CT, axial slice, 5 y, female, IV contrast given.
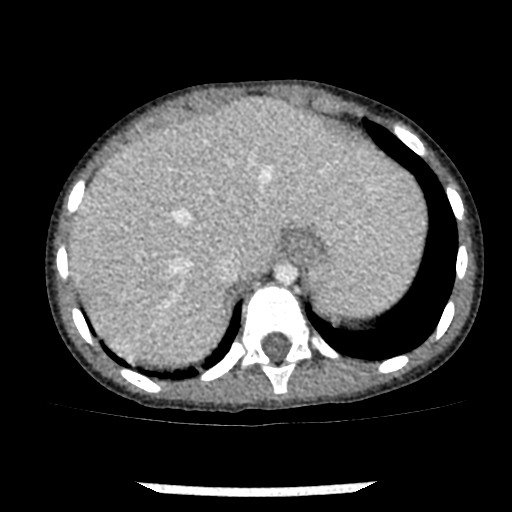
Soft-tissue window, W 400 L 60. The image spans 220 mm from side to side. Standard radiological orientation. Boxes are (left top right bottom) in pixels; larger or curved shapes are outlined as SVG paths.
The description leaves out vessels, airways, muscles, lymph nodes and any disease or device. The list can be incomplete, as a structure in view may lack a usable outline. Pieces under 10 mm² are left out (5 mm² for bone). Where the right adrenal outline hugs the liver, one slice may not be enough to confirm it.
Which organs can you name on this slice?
Vertebral canal, right lung, left lung, esophagus, liver and spleen.
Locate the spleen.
Outline M416 233H422L425 239L421 256L409 284L395 303L380 312L361 317L327 314L318 309V288L336 264Z; area 10.7 cm².
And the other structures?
- Vertebral canal: outline M273 332L282 333L289 342V349L287 353L279 360H273L266 354L262 348L263 338L266 335Z
- Right lung: outline M237 309L239 314V321L237 330L231 340L229 348L221 358L210 363L209 362L213 358L214 353L220 350V346L228 333L234 317V313Z
- Left lung: outline M367 122L384 128L425 163L449 203L457 233L453 282L437 322L418 345L378 359L357 357L334 348L309 317L311 313L334 330L345 332H375L385 328L407 309L406 299L416 284L426 257L430 208L424 189L405 165L376 142L366 128Z; area 15.7 cm²
- Esophagus: (281 230 303 254)
- Liver: outline M254 96L284 102L402 169L421 194L426 214L425 227L345 257L333 258L315 228L305 224L287 225L278 233L274 261L259 273L249 271L233 254L221 253L211 266L215 277L225 286L229 316L216 345L201 358L180 366H159L130 359L117 352L98 332L76 287L70 261V236L82 200L101 168L128 145L235 100Z; area 100.9 cm²
- Bone: (56 247 68 278); (67 181 84 211); (72 308 91 343); (121 369 160 392); outline M270 286L284 288L294 297L307 329V347L310 355L293 363V369L287 378L286 391L274 392L262 363L243 365L246 355L244 353L225 373L212 380H203L202 375L220 362L235 342L242 346L244 344L242 338L247 306L259 289Z with a hole M273 330L285 333L292 342L286 357L291 363L280 368L266 364L269 360L260 345L261 338Z; (312 337 337 358); (379 356 408 372); (395 126 424 154); (436 302 454 338); (447 187 463 219); (456 246 467 278)
- Body surface (skin): outline M272 79L311 80L363 95L412 121L446 155L471 196L481 231L483 277L471 327L458 348L436 369L403 387L360 401L239 413L163 410L130 401L106 388L86 371L68 349L54 321L46 288L45 250L50 218L59 192L90 145L136 107L163 94L197 84Z